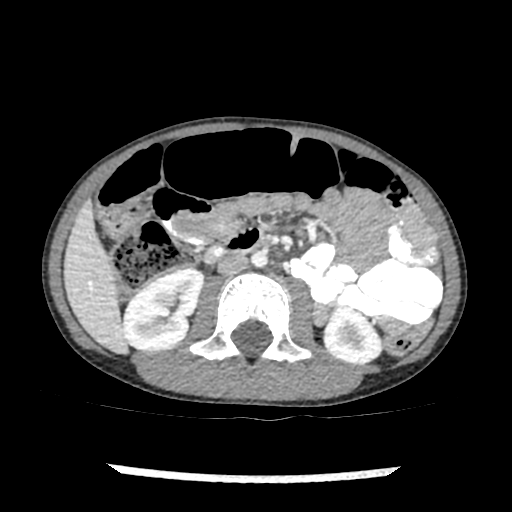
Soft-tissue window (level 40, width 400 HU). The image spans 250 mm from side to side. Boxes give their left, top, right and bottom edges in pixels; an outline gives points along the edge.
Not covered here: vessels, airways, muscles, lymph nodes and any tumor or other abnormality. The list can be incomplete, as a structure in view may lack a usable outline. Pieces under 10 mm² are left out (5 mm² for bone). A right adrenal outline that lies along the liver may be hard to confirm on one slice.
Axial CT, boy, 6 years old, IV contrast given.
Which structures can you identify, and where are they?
| Structure | Location |
|---|---|
| Liver | outline (88, 199) (94, 229) (111, 268) (127, 354) (111, 351) (94, 340) (75, 316) (66, 295) (64, 261) (68, 239) (76, 218); area 13.1 cm² |
| Duodenum | outline (251, 227) (260, 229) (264, 233) (266, 238) (277, 247) (276, 249) (262, 246) (247, 254) (228, 254) (213, 263) (208, 263) (205, 261) (204, 255) (214, 243) (226, 236); area 3.2 cm² |
| Small bowel | outline (364, 155) (381, 161) (403, 179) (431, 222) (441, 254) (440, 303) (425, 319) (398, 333) (382, 330) (357, 309) (344, 305) (334, 308) (322, 326) (313, 323) (312, 295) (305, 283) (291, 275) (289, 262) (319, 241) (338, 242) (337, 233) (316, 216) (293, 207) (280, 207) (253, 217) (239, 215) (237, 218) (242, 225) (238, 229) (207, 245) (195, 245) (177, 239) (154, 216) (148, 203) (150, 194) (160, 186) (205, 202) (266, 195) (299, 195) (316, 201) (328, 190) (341, 191) (343, 177); area 53.6 cm² |
| Large bowel | outline (250, 126) (274, 126) (323, 138) (334, 145) (339, 158) (341, 147) (353, 149) (359, 155) (345, 172) (340, 173) (339, 183) (318, 199) (295, 193) (268, 193) (205, 200) (169, 187) (162, 178) (143, 196) (143, 203) (177, 243) (198, 253) (198, 262) (152, 279) (121, 301) (110, 258) (112, 243) (102, 231) (94, 208) (101, 184) (128, 154) (151, 142) (161, 141) (165, 145) (172, 139) (192, 134); outline (430, 317) (435, 317) (436, 319) (433, 326) (424, 339) (414, 348) (401, 356) (393, 355) (387, 351) (383, 343) (383, 337) (385, 335) (400, 335) (409, 329) (421, 324); area 49.4 cm² |
| Right kidney | outline (190, 267) (202, 274) (203, 281) (194, 310) (185, 317) (188, 330) (181, 341) (173, 347) (161, 350) (140, 349) (131, 345) (125, 337) (123, 323) (124, 313) (131, 299) (155, 280); area 11.1 cm² |
| Left kidney | left=324, top=308, right=381, bottom=363; area 5.8 cm² |
| Bone | outline (244, 274) (267, 277) (285, 291) (288, 296) (289, 337) (295, 345) (309, 352) (307, 357) (292, 361) (265, 357) (264, 352) (272, 342) (273, 335) (267, 324) (256, 317) (245, 319) (232, 330) (230, 338) (237, 349) (233, 355) (209, 359) (190, 349) (193, 344) (208, 339) (214, 333) (218, 306) (225, 287) (234, 278) |
| Body surface (skin) | outline (213, 119) (263, 124) (300, 122) (341, 130) (369, 143) (417, 174) (432, 188) (446, 208) (459, 237) (467, 286) (459, 321) (445, 346) (429, 364) (409, 379) (363, 399) (325, 407) (268, 407) (197, 403) (161, 397) (105, 373) (72, 348) (54, 321) (42, 282) (46, 237) (64, 198) (91, 167) (110, 154) (162, 130) |